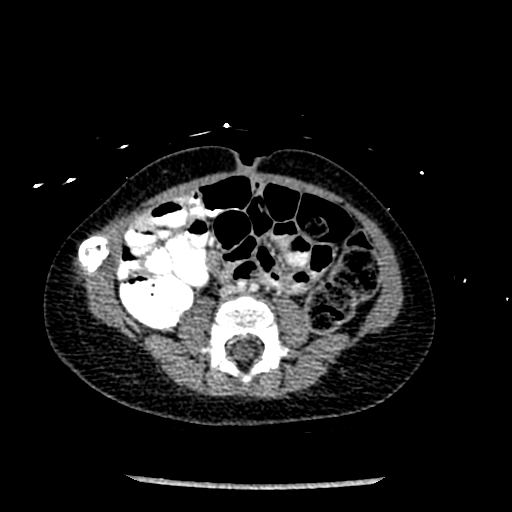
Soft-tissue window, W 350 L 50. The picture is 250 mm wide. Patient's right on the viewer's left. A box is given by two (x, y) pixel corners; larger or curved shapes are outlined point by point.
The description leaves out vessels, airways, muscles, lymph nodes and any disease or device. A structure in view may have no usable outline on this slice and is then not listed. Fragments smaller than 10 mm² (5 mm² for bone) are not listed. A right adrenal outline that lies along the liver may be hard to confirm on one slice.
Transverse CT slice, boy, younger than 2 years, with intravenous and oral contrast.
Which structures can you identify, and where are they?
- Small bowel: outline (236, 173) (272, 180) (333, 200) (352, 215) (357, 228) (345, 238) (334, 265) (325, 277) (300, 297) (291, 297) (269, 285) (248, 280) (223, 284) (212, 281) (197, 293) (193, 304) (173, 328) (144, 326) (126, 311) (118, 294) (116, 261) (124, 230) (136, 214) (149, 206)
- Large bowel: outline (358, 230) (368, 233) (378, 255) (382, 271) (380, 285) (374, 294) (367, 297) (359, 296) (356, 299) (354, 314) (347, 322) (328, 334) (317, 335) (303, 322) (304, 303) (336, 265) (347, 238)
- Bone: outline (243, 296) (260, 301) (267, 306) (273, 316) (270, 325) (274, 324) (277, 329) (279, 346) (282, 349) (286, 348) (287, 351) (279, 357) (276, 367) (253, 374) (251, 371) (262, 359) (265, 344) (259, 336) (248, 331) (245, 334) (234, 334) (223, 345) (225, 358) (238, 371) (234, 375) (222, 371) (218, 364) (213, 367) (211, 353) (207, 349) (203, 350) (212, 347) (210, 341) (212, 327) (218, 324) (216, 317) (221, 306); (242, 376)-(250, 381)
- Body surface (skin): outline (206, 144) (222, 146) (249, 158) (283, 149) (317, 153) (357, 178) (396, 220) (417, 252) (429, 279) (435, 325) (431, 345) (421, 365) (390, 397) (359, 413) (331, 419) (275, 426) (195, 425) (125, 407) (85, 384) (58, 358) (46, 333) (43, 299) (48, 271) (62, 243) (136, 171) (175, 150)